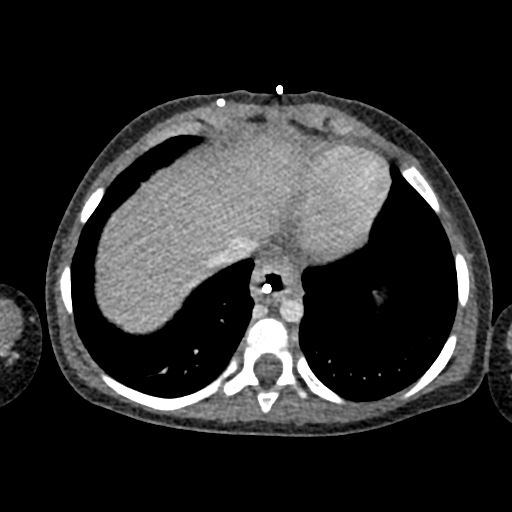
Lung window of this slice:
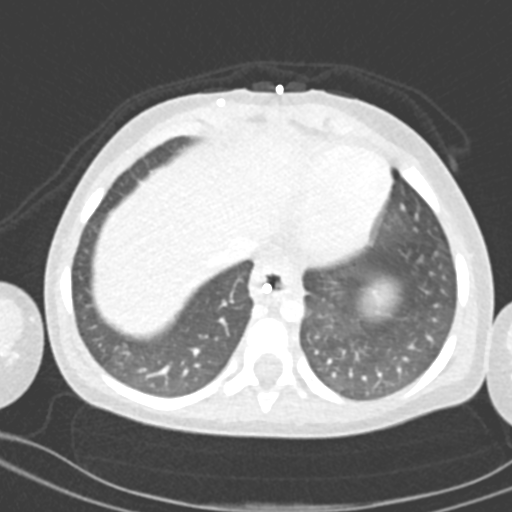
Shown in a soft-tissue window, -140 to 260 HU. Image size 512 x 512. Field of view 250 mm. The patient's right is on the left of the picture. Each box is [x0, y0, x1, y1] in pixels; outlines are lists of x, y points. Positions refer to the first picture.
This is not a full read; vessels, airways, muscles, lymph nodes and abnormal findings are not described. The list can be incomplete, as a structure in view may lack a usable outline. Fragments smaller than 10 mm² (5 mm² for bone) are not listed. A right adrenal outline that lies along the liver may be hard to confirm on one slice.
Pediatric CT, axial slice, 3 y, boy, with contrast.
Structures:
| Label | Position |
|---|---|
| Spinal canal | [254, 354, 281, 382] |
| Right lung | outline 177,137 196,141 165,165 150,171 110,211 101,227 95,244 91,282 97,311 121,333 149,338 171,323 191,295 207,280 245,260 253,265 247,283 253,305 237,346 217,375 190,393 164,397 145,393 119,381 91,355 76,326 72,303 72,262 86,223 112,183 147,152; 38.3 cm² |
| Left lung | outline 392,167 428,204 445,232 455,268 457,301 449,333 437,356 420,376 389,395 356,401 325,385 310,367 300,347 300,323 305,311 302,276 308,268 347,260 370,243 374,224 390,192 with a hole 379,285 385,285 391,296 385,305 377,308 370,303 369,292; 54.5 cm² |
| Heart | outline 330,139 353,141 375,150 387,164 390,184 364,238 355,248 337,257 311,259 295,248 290,234 292,170 306,146; 23.1 cm² |
| Esophagus | [251, 255, 296, 303]; 4.2 cm² |
| Liver | outline 255,136 279,138 299,148 289,175 284,227 264,239 238,236 227,246 210,253 207,264 213,272 198,282 173,314 158,327 148,331 129,331 110,320 98,303 95,268 100,242 112,216 143,184 176,162 197,152; 54.7 cm² |
| Bones | [60, 270, 71, 309]; [81, 190, 102, 220]; outline 106,378 109,378 137,392 165,399 180,398 194,394 216,381 218,381 219,384 212,393 193,403 176,409 157,409 134,401 117,392 106,382; outline 266,318 278,321 285,330 286,342 284,348 291,357 293,382 284,385 278,383 278,379 283,370 282,361 274,353 265,352 253,364 253,373 257,382 255,384 245,385 232,394 226,393 224,386 244,366 244,354 248,346 250,329 257,322; [226, 364, 235, 374]; [258, 392, 276, 410]; [295, 386, 306, 398]; outline 301,359 305,361 315,377 336,395 339,400 338,401 331,401 326,399 315,393 310,388 298,370 298,362; outline 410,168 415,169 431,189 437,201 436,208 434,208 405,177 404,172; outline 452,337 455,339 455,344 452,353 445,365 433,379 420,389 413,393 410,393 411,390 436,360 447,341; [456, 256, 469, 303] |
| Skin surface | outline 236,90 278,94 323,92 362,102 404,124 433,151 453,179 475,221 485,247 495,299 511,309 510,419 487,395 476,393 451,405 390,425 345,435 276,437 269,434 228,435 189,431 134,419 85,399 50,359 41,362 27,386 16,397 1,403 1,284 31,296 42,292 50,250 62,218 96,157 129,122 155,106 186,96 |